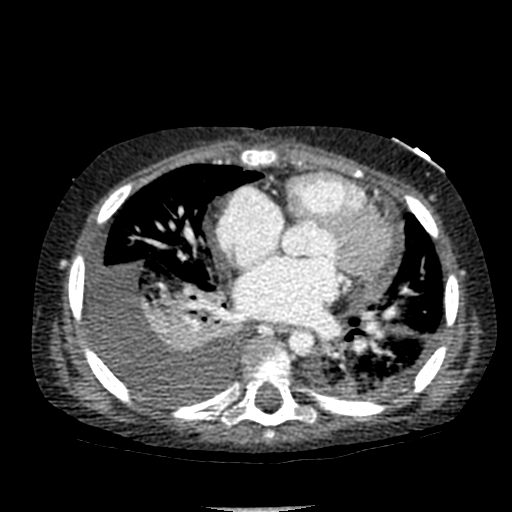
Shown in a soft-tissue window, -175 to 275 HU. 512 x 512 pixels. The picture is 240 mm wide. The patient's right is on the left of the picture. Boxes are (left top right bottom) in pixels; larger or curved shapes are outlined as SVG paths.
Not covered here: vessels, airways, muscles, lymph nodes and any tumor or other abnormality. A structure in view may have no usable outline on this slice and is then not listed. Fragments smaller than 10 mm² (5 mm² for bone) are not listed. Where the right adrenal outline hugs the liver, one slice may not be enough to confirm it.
Transverse CT slice, boy aged 4, contrast-enhanced.
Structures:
Vertebral canal: (256 386 281 408)
Right lung: outline M195 163L236 165L261 174L252 182L216 196L207 206L199 233L187 221L181 229L182 240L176 247L177 257L181 261L199 259L211 288L206 290L177 277L158 275L140 260L105 263L108 232L125 202L163 174Z
Left lung: outline M406 212L417 219L437 247L444 271V320L425 342L412 366L381 381L370 382L355 373L354 363L366 352H378L393 331L397 311L386 305L384 294L400 260L402 217Z
Heart: outline M292 171L331 172L358 180L383 194L399 216L403 238L397 267L380 295L355 312L316 321L269 319L243 304L222 274L214 251L212 230L216 212L224 198L254 180Z
Esophagus: (273 323 292 335)
Bone: (68 257 84 317); outline M88 352H92L100 359L112 374L122 383L126 390V400H123L116 396L107 389L98 379L88 362Z; outline M124 186L129 187L128 194L106 219L103 221H99L98 215L102 206L114 192Z; outline M235 384H237L239 389V396L220 410L217 414L212 413L208 419H187L179 417L176 414L180 408L209 400L216 395L231 388Z; outline M282 352L289 360V368L284 376L288 380L287 387L291 397L298 406L311 409L315 413L314 419L310 422L299 419H287L274 425H265L244 418L228 426L222 420L225 412L242 401L248 390L247 386L257 378L255 375L267 360Z with a hole M267 379L280 391L283 398V405L273 414H265L253 402L256 389Z; (242 150 275 165); (264 430 273 438); (318 396 381 416); outline M408 196L416 199L428 211L435 223L437 229L436 235L431 234L423 226L411 210L406 200Z; outline M440 348H443L444 356L439 369L430 381L421 390L417 391V375L432 355Z; (445 277 458 323)
Body surface (skin): outline M290 125L346 127L399 140L430 157L456 189L483 251L496 318L491 353L460 408L441 424L380 441L304 452L240 455L145 445L88 425L55 406L42 392L32 364L33 296L46 231L59 203L79 174L108 148L159 130L187 126Z